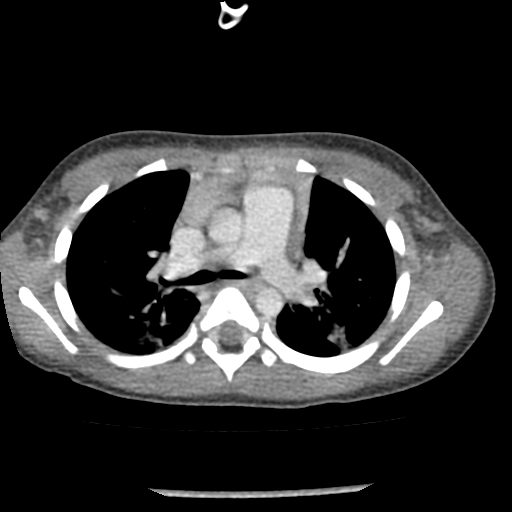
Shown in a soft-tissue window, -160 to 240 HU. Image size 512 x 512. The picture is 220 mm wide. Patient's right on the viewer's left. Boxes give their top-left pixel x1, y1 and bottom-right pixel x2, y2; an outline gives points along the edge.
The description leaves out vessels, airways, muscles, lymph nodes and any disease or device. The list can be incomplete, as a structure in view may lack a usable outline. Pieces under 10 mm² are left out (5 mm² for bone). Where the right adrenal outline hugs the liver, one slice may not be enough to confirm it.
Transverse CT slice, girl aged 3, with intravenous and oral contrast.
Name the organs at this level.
Vertebral canal, right lung, left lung and thymus.
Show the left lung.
Outline [317, 177, 348, 191, 372, 213, 385, 232, 395, 269, 391, 300, 377, 327, 362, 342, 353, 345, 347, 339, 345, 329, 332, 324, 326, 338, 338, 351, 327, 356, 294, 349, 281, 339, 276, 328, 278, 316, 285, 307, 321, 309, 332, 296, 328, 286, 330, 272, 304, 252, 312, 185].
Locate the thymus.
Outline [256, 169, 284, 170, 310, 176, 311, 182, 309, 185, 308, 199, 306, 201, 299, 200, 296, 191, 285, 183, 271, 180, 254, 180, 237, 182, 227, 186, 197, 211, 188, 207, 185, 203, 191, 186, 204, 176, 221, 172, 238, 172].
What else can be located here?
Vertebral canal: outline [225, 321, 235, 321, 243, 327, 245, 332, 245, 338, 240, 345, 228, 346, 223, 345, 217, 341, 215, 337, 216, 327, 220, 323]
Right lung: outline [170, 170, 184, 171, 189, 181, 171, 227, 167, 248, 146, 252, 154, 262, 145, 279, 155, 285, 155, 293, 160, 300, 176, 290, 189, 292, 198, 302, 197, 311, 184, 331, 173, 339, 167, 341, 158, 333, 147, 330, 139, 341, 150, 343, 150, 351, 122, 351, 96, 337, 72, 303, 66, 277, 72, 238, 87, 214, 103, 198, 146, 174]
Bone: outline [21, 287, 26, 287, 32, 293, 57, 324, 66, 339, 76, 348, 76, 350, 73, 353, 66, 348, 60, 339, 36, 312, 22, 303, 19, 297, 19, 289]; x1=53 y1=226 x2=71 y2=262; outline [56, 282, 60, 283, 68, 295, 75, 314, 74, 320, 77, 327, 76, 330, 64, 319, 58, 307, 54, 293, 54, 287]; x1=79 y1=184 x2=107 y2=212; outline [192, 325, 196, 329, 195, 340, 173, 358, 161, 363, 132, 368, 118, 365, 109, 358, 109, 356, 111, 355, 133, 357, 148, 356, 162, 352, 175, 346, 183, 340, 190, 332]; x1=137 y1=159 x2=165 y2=175; x1=187 y1=354 x2=193 y2=362; outline [227, 287, 236, 288, 247, 302, 259, 324, 255, 331, 252, 331, 241, 325, 234, 319, 226, 319, 206, 330, 201, 328, 200, 323, 206, 315, 207, 310, 219, 292]; outline [252, 336, 257, 338, 259, 347, 234, 370, 230, 379, 228, 379, 223, 369, 205, 352, 202, 347, 202, 342, 204, 339, 209, 338, 215, 344, 217, 349, 216, 351, 219, 354, 237, 355, 243, 352, 244, 344]; outline [265, 323, 267, 323, 271, 333, 280, 342, 290, 349, 308, 356, 329, 358, 348, 353, 374, 342, 377, 343, 377, 346, 369, 357, 348, 370, 335, 373, 317, 372, 284, 361, 262, 338]; x1=262 y1=350 x2=275 y2=365; x1=296 y1=160 x2=315 y2=171; x1=344 y1=179 x2=374 y2=204; outline [433, 301, 437, 301, 441, 304, 441, 314, 437, 318, 420, 328, 387, 363, 381, 363, 380, 360, 395, 347, 417, 321, 425, 309]; x1=386 y1=220 x2=404 y2=254; x1=392 y1=272 x2=409 y2=319
Body surface (skin): outline [134, 130, 202, 134, 335, 132, 367, 138, 390, 148, 417, 169, 485, 252, 493, 272, 494, 299, 483, 329, 454, 364, 424, 383, 371, 399, 294, 409, 139, 401, 87, 387, 38, 367, 18, 347, 1, 305, 1, 228, 72, 151, 101, 136]